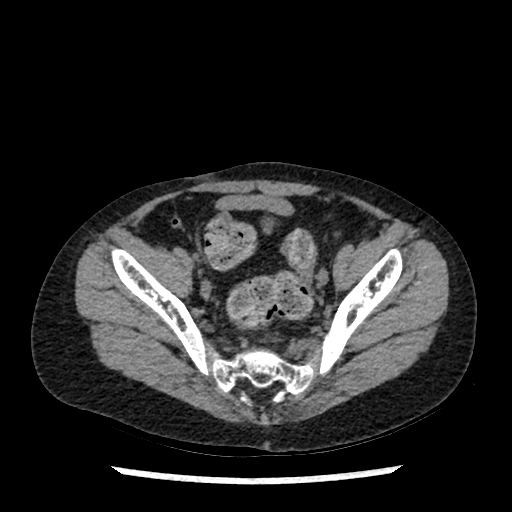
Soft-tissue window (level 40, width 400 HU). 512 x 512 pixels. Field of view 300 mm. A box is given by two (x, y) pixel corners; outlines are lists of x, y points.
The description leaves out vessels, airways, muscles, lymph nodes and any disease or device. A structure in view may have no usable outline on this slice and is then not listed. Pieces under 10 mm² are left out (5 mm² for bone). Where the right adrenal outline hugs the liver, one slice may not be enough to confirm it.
Axial CT, boy aged 10.
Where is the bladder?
At (215, 194)-(294, 215); area 4.1 cm².
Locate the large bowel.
At (170, 216)-(180, 228); (203, 212)-(258, 271); outline (295, 228) (309, 232) (315, 243) (316, 255) (311, 282) (315, 301) (312, 309) (299, 319) (275, 316) (268, 325) (258, 328) (244, 328) (234, 324) (225, 308) (228, 293) (234, 285) (247, 278) (272, 275) (280, 270) (292, 271) (293, 268) (280, 253) (279, 247) (283, 237); (259, 214)-(280, 234); (324, 213)-(333, 220); area 28.4 cm².
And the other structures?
Bone: outline (117, 249) (128, 253) (185, 306) (201, 337) (207, 368) (206, 374) (196, 365) (170, 325) (120, 279) (112, 258) (112, 252); outline (254, 352) (272, 354) (292, 365) (308, 365) (312, 369) (310, 375) (311, 384) (308, 389) (301, 394) (292, 393) (288, 391) (285, 382) (281, 379) (274, 380) (266, 387) (259, 387) (251, 381) (248, 375) (243, 377) (238, 375) (233, 381) (233, 385) (225, 391) (214, 376) (214, 362) (216, 360) (231, 362) (237, 357) (240, 358); (274, 392)-(283, 403); outline (392, 249) (396, 249) (401, 258) (399, 277) (388, 293) (350, 334) (335, 361) (326, 371) (321, 373) (322, 347) (340, 304) (364, 276)
Body surface (skin): outline (255, 162) (298, 164) (367, 180) (416, 205) (450, 234) (469, 268) (477, 306) (471, 358) (450, 394) (437, 406) (398, 429) (362, 443) (305, 453) (271, 453) (173, 441) (78, 409) (55, 397) (36, 371) (31, 328) (46, 274) (68, 239) (95, 213) (128, 192) (166, 180)